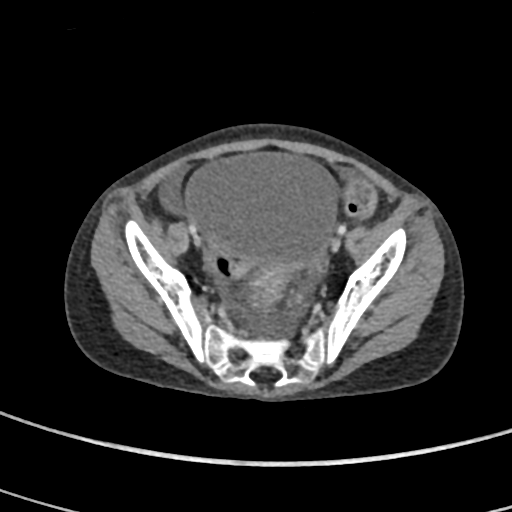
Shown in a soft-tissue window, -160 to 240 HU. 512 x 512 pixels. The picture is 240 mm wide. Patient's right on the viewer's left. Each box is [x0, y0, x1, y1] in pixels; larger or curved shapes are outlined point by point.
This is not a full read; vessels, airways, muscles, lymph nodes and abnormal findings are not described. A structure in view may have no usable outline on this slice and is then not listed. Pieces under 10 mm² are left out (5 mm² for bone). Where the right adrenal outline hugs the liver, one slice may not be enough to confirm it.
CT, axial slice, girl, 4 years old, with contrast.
Structures:
[{"structure": "large intestine", "location": ["outline 184,163 188,163 191,165 184,173 180,187 183,203 189,212 189,215 187,217 177,216 165,211 160,203 158,194 158,189 162,181", "[206, 248, 249, 281]", "[340, 164, 377, 219]"], "area": "about 7.8 cm² on this slice"},
{"structure": "urinary bladder", "location": ["outline 264,151 311,158 327,169 335,183 337,205 329,238 320,251 303,261 269,260 239,251 210,234 186,203 187,182 199,168 221,158"], "area": "about 29.3 cm² on this slice"},
{"structure": "rectum", "location": ["[246, 262, 297, 311]"], "area": "about 3.9 cm² on this slice"},
{"structure": "gonad (ovary)", "location": ["[315, 257, 329, 272]"]},
{"structure": "skeleton", "location": ["outline 130,221 137,224 163,260 185,278 190,290 189,302 201,329 204,355 206,332 211,326 241,342 285,341 287,349 284,353 289,358 299,359 306,352 308,339 321,331 323,360 317,365 311,381 306,385 295,382 276,385 283,372 274,363 259,362 247,374 253,382 250,385 224,380 200,361 165,302 134,261 126,238 126,226 with a hole 235,344 244,347 252,357 238,364 227,363 225,351", "outline 399,229 404,231 405,247 397,269 363,311 337,355 328,362 329,329 339,309 339,300 350,276"]},
{"structure": "outer skin contour", "location": ["outline 249,123 296,125 337,137 402,176 438,208 459,251 464,279 464,309 455,348 436,374 415,385 383,393 264,403 207,397 140,383 100,367 79,348 66,318 64,277 73,240 95,201 122,176 164,152 203,134"]}]